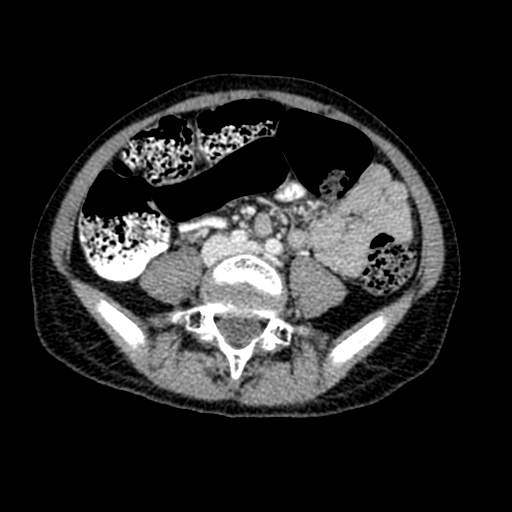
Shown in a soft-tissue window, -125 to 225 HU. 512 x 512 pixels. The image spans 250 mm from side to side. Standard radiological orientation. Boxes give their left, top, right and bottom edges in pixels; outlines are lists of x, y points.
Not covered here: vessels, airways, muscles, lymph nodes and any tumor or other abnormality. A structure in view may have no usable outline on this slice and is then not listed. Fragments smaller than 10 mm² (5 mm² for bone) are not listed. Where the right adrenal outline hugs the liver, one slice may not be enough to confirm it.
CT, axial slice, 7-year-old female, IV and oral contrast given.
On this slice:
| Structure | Location |
|---|---|
| Large intestine | outline (230, 99) (278, 102) (347, 122) (370, 137) (375, 153) (359, 179) (336, 199) (321, 197) (297, 178) (290, 177) (270, 191) (247, 193) (215, 209) (177, 221) (167, 245) (134, 278) (112, 281) (100, 277) (84, 257) (78, 233) (81, 207) (97, 174) (133, 134) (151, 122); outline (380, 232) (390, 235) (405, 246) (415, 250) (416, 253) (415, 267) (411, 277) (398, 290) (383, 299) (378, 297) (361, 277) (362, 269) (367, 262) (371, 240) |
| Small intestine | outline (374, 163) (386, 167) (403, 186) (411, 212) (413, 237) (407, 240) (384, 231) (373, 233) (369, 237) (361, 269) (355, 277) (342, 275) (322, 263) (311, 251) (299, 218) (282, 206) (214, 229) (196, 239) (178, 231) (182, 223) (210, 216) (245, 200) (272, 195) (291, 180) (318, 200) (338, 202) (354, 189) |
| Skeleton | outline (102, 302) (106, 302) (109, 304) (136, 325) (141, 332) (141, 340) (133, 344) (128, 342) (99, 311); outline (208, 304) (220, 304) (226, 308) (224, 311) (215, 312) (213, 314) (213, 321) (218, 334) (230, 347) (238, 350) (253, 342) (251, 352) (237, 378) (232, 376) (230, 362) (221, 348) (220, 340) (216, 335) (208, 339) (202, 333) (190, 330) (183, 323) (176, 323) (173, 320) (173, 317) (179, 312) (186, 312) (196, 307) (206, 306); outline (239, 255) (246, 257) (253, 256) (266, 264) (281, 283) (280, 288) (275, 292) (271, 292) (263, 288) (259, 288) (246, 280) (233, 282) (224, 280) (217, 281) (214, 277) (214, 271) (230, 258); outline (262, 310) (272, 312) (274, 318) (287, 324) (292, 329) (290, 335) (290, 343) (288, 345) (281, 345) (279, 343) (276, 343) (272, 349) (267, 349) (264, 347) (263, 333) (271, 318) (260, 315) (258, 312); outline (376, 318) (380, 318) (383, 324) (379, 332) (350, 357) (342, 361) (336, 361) (333, 355) (334, 349) (344, 340) |
| Outer skin contour | outline (220, 73) (303, 78) (347, 96) (405, 142) (428, 170) (445, 200) (455, 229) (460, 259) (459, 292) (447, 337) (438, 356) (423, 373) (375, 403) (312, 418) (237, 418) (200, 413) (157, 403) (88, 379) (52, 357) (38, 339) (30, 287) (32, 241) (40, 216) (64, 174) (100, 133) (134, 108) (184, 82) |